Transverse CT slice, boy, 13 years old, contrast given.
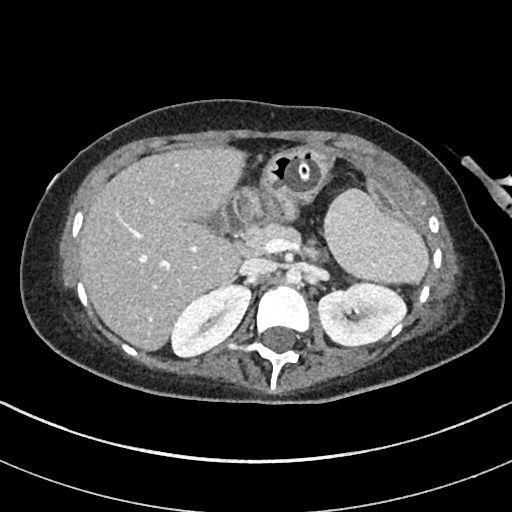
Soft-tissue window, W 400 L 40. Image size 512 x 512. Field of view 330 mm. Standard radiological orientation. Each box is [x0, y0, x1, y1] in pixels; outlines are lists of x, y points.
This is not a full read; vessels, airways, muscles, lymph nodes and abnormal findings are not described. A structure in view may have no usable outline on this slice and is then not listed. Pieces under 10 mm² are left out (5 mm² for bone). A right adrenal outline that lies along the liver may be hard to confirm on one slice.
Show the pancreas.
At [242, 224, 300, 250]; outline 310,237 313,237 316,240 316,248 324,249 327,252 327,259 322,261 314,261 304,252 302,248.
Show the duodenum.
Outline 234,190 234,203 236,211 238,215 248,225 245,230 240,233 233,233 230,231 222,211 225,200.
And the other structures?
- Vertebral canal: [263, 327, 294, 351]
- Liver: outline 196,148 224,148 245,154 241,173 221,204 193,216 200,227 223,238 236,250 239,265 229,277 192,299 180,311 162,345 154,349 143,348 116,332 94,306 80,266 82,229 99,193 121,171 150,156
- Gallbladder: [201, 212, 226, 232]
- Spleen: outline 349,188 364,192 382,213 407,224 420,236 427,250 428,262 417,283 365,279 347,271 335,258 325,238 324,221 334,199
- Stomach: outline 299,146 315,148 329,160 327,178 319,193 310,202 299,206 297,217 292,221 246,221 236,206 238,191 244,186 259,188 266,164 277,154
- Right adrenal: [220, 275, 237, 284]
- Right kidney: outline 233,284 245,286 250,292 248,304 236,327 226,338 209,349 192,356 178,356 172,348 171,337 174,325 181,313 197,298
- Left kidney: outline 362,282 379,285 398,294 405,303 405,314 381,338 360,345 343,345 334,341 322,326 319,301 332,292 344,291
- Bone: [72, 213, 82, 235]; [78, 283, 86, 304]; [123, 345, 136, 355]; outline 255,343 261,344 277,354 292,351 298,355 297,361 287,361 280,367 275,378 275,387 273,389 271,388 272,373 274,368 272,362 268,358 263,357 256,349 247,348; [257, 286, 308, 332]; [392, 324, 401, 335]; [420, 286, 428, 301]; [429, 217, 438, 231]; [434, 249, 440, 267]
- Body surface (skin): outline 216,98 325,106 360,112 385,122 431,152 458,184 472,218 488,237 501,266 505,287 503,309 488,337 467,353 394,385 323,403 283,405 153,395 99,377 54,351 31,326 20,292 24,239 49,183 80,151 121,124 165,106